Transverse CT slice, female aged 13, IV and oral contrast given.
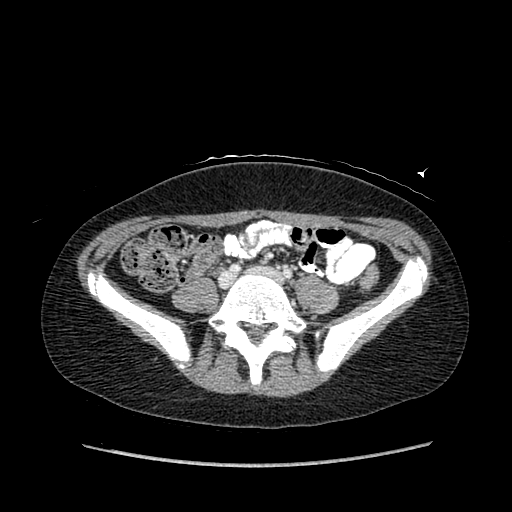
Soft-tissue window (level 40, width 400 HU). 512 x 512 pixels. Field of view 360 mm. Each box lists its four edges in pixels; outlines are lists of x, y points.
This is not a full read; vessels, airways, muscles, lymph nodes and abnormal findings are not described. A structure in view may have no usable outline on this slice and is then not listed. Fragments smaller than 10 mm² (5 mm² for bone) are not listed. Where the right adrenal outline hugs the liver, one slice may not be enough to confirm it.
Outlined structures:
Large intestine: outline (163, 224) (175, 224) (195, 234) (213, 232) (220, 238) (221, 253) (202, 276) (165, 293) (155, 294) (141, 285) (136, 276) (124, 273) (120, 252) (130, 238) (137, 236) (143, 239) (151, 229); left=358, top=262, right=379, bottom=292
Small intestine: outline (260, 220) (311, 228) (342, 227) (354, 242) (372, 246) (375, 256) (360, 273) (340, 284) (304, 271) (298, 261) (301, 252) (284, 244) (269, 245) (251, 259) (232, 257) (224, 252) (222, 240) (225, 235) (235, 234)
Skeleton: outline (90, 273) (93, 274) (96, 281) (101, 276) (122, 297) (134, 305) (176, 325) (181, 330) (188, 349) (189, 355) (187, 360) (172, 358) (163, 346) (138, 323) (102, 303) (98, 296) (90, 291) (88, 285) (88, 275); outline (260, 275) (273, 280) (282, 289) (296, 316) (305, 326) (298, 332) (285, 327) (282, 329) (282, 335) (290, 337) (295, 346) (289, 351) (271, 351) (262, 364) (261, 380) (258, 384) (253, 384) (245, 357) (237, 348) (226, 343) (226, 333) (217, 330) (209, 320) (219, 311) (231, 288) (241, 277) with a hole (238, 320) (256, 324) (273, 321) (279, 326) (256, 348) (236, 325); outline (417, 258) (423, 262) (427, 272) (426, 278) (422, 280) (421, 292) (400, 304) (367, 328) (352, 344) (336, 367) (322, 371) (317, 362) (324, 351) (324, 343) (330, 328) (361, 315) (379, 304) (396, 286) (408, 261) (415, 262)
Outer skin contour: outline (229, 160) (285, 160) (337, 170) (389, 190) (427, 215) (455, 258) (469, 308) (463, 352) (443, 383) (422, 397) (362, 417) (309, 427) (260, 429) (203, 425) (131, 411) (81, 389) (57, 370) (44, 344) (40, 314) (48, 277) (70, 237) (98, 213) (159, 182) (201, 166)